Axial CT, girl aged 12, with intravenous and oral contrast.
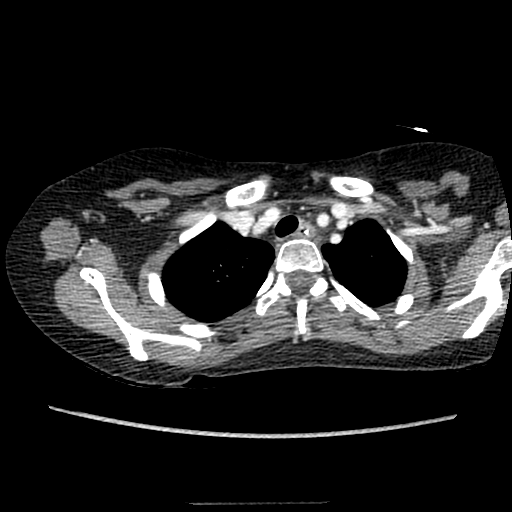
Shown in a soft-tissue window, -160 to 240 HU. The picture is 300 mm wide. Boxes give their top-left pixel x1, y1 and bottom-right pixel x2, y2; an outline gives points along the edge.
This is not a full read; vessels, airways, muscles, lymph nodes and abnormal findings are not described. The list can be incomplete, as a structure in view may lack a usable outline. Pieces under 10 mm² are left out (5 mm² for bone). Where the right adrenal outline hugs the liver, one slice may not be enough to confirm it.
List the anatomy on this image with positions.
- Right lung: outline [217, 222, 222, 222, 243, 238, 268, 244, 273, 249, 273, 260, 248, 303, 224, 317, 204, 321, 177, 307, 166, 294, 162, 281, 164, 268, 170, 259]; x1=276 y1=217 x2=291 y2=235
- Vertebral canal: outline [297, 270, 305, 270, 314, 278, 313, 284, 308, 289, 300, 292, 293, 290, 288, 285, 286, 280, 287, 276, 290, 273]
- Esophagus: x1=296 y1=223 x2=315 y2=238
- Left lung: outline [362, 220, 372, 220, 379, 225, 405, 264, 405, 278, 401, 290, 393, 299, 378, 305, 367, 303, 341, 283, 322, 252, 325, 244, 336, 246, 344, 239, 346, 231]
- Bone: outline [85, 268, 92, 268, 103, 276, 111, 306, 133, 327, 152, 334, 183, 336, 185, 334, 183, 330, 184, 325, 201, 324, 208, 330, 208, 335, 199, 339, 199, 347, 197, 349, 187, 345, 145, 338, 141, 342, 141, 346, 146, 356, 143, 359, 136, 358, 130, 351, 125, 335, 104, 307, 97, 290, 82, 278, 80, 274]; outline [154, 274, 159, 278, 163, 290, 163, 301, 161, 303, 157, 303, 150, 294, 150, 277]; outline [209, 216, 213, 216, 212, 223, 193, 237, 185, 241, 181, 240, 180, 238, 183, 233, 193, 227, 200, 220, 203, 220]; outline [251, 182, 263, 183, 264, 188, 261, 196, 255, 201, 245, 205, 229, 205, 227, 202, 228, 193, 237, 186]; outline [294, 240, 306, 240, 314, 244, 321, 259, 321, 268, 317, 271, 297, 268, 284, 272, 282, 276, 289, 291, 287, 293, 280, 293, 263, 313, 259, 313, 256, 308, 260, 298, 260, 288, 270, 275, 275, 278, 279, 275, 280, 273, 276, 267, 276, 263, 280, 250, 283, 245]; x1=297 y1=301 x2=305 y2=332; x1=311 y1=279 x2=327 y2=295; outline [335, 178, 358, 178, 366, 182, 370, 186, 371, 190, 369, 193, 361, 196, 345, 195, 339, 192, 334, 187, 332, 182]; outline [336, 284, 345, 288, 363, 304, 370, 308, 375, 313, 376, 316, 374, 318, 367, 317, 351, 306, 346, 306, 342, 309, 339, 309, 333, 302, 333, 298, 338, 293, 336, 289]; x1=392 y1=236 x2=412 y2=259; x1=397 y1=295 x2=411 y2=313; outline [505, 239, 510, 240, 511, 262, 510, 267, 504, 270, 499, 277, 502, 303, 488, 318, 479, 333, 472, 337, 467, 337, 465, 332, 483, 310, 487, 299, 481, 295, 459, 305, 453, 305, 472, 291, 477, 277, 489, 261, 494, 250]
- Body surface (skin): outline [424, 140, 458, 144, 484, 154, 495, 168, 505, 203, 510, 209, 510, 302, 489, 356, 473, 367, 456, 371, 387, 371, 301, 366, 224, 377, 199, 377, 176, 387, 144, 387, 87, 367, 49, 339, 20, 306, 6, 274, 6, 245, 36, 197, 51, 184, 123, 152, 138, 148, 175, 148, 218, 160, 299, 163, 347, 158]